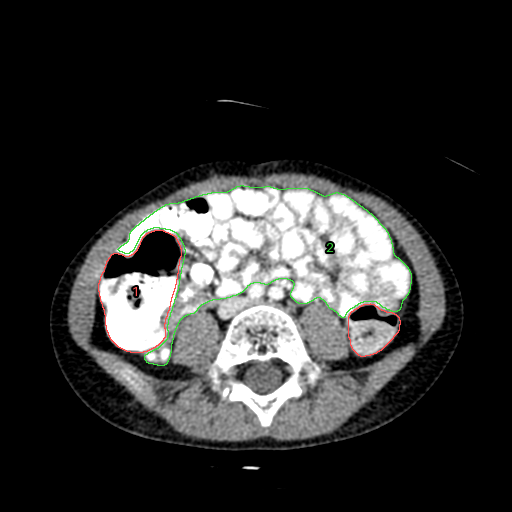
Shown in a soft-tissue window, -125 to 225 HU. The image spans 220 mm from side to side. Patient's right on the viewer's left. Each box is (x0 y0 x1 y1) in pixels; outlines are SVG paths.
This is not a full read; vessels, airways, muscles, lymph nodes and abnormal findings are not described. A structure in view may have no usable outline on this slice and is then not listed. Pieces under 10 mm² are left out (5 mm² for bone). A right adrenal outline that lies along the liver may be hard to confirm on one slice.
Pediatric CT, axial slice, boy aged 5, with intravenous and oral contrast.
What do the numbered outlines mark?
1: large intestine
2: small intestine
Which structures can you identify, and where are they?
Large intestine: outline M154 230L174 235L180 245L177 279L165 319V337L147 351L130 352L118 347L108 335L98 283L111 254H132L142 237Z; (348 303 400 356)
Small intestine: outline M240 185L308 188L324 196L338 192L366 209L386 229L394 254L411 273L410 289L400 309L391 311L375 301H364L341 317L319 297L307 303L296 302L290 296L294 284L289 279L279 278L268 284L254 282L236 295L210 300L194 313L184 316L175 329L167 363L146 362L144 355L157 348L168 335L167 324L178 289L184 246L175 232L154 227L140 236L129 253L117 249L128 240L136 225L165 204L211 192H226Z
Bones: outline M260 306L275 308L289 316L309 358L297 372L301 393L286 399L266 426L262 425L257 414L248 405L241 400L232 401L229 398L232 385L242 384L255 394L267 395L293 376L295 372L292 366L276 356L263 360L248 359L230 366L226 371L215 362L231 324L245 310Z; (223 388 229 396)
Skin surface: outline M286 158L318 162L371 184L407 209L437 243L453 270L463 308L457 347L439 379L419 403L390 423L352 439L302 449L229 452L180 446L132 435L98 417L66 382L51 341L52 299L71 260L118 211L188 168L217 160Z